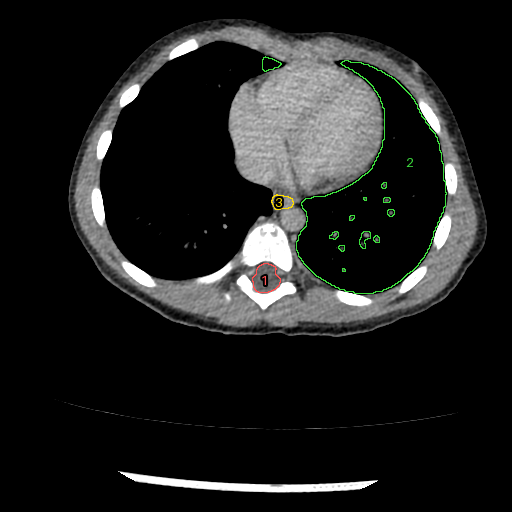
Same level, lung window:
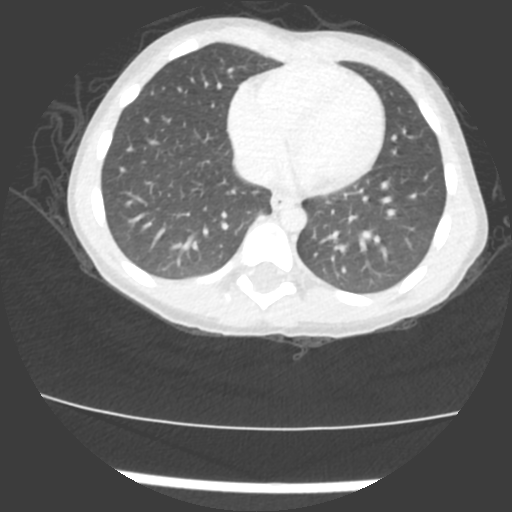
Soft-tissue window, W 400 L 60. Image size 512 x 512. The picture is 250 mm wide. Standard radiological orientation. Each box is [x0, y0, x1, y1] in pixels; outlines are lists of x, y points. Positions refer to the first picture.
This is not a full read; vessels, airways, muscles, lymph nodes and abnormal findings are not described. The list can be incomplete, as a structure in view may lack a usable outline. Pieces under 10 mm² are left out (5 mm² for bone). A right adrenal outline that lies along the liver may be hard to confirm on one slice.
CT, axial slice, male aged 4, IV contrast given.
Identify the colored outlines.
1: spinal canal
2: left lung
3: esophagus
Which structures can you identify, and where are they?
| Structure | Location |
|---|---|
| Spinal canal | [252, 263, 280, 292] |
| Right lung | outline 213,42 236,44 249,50 249,76 238,86 227,111 233,167 249,184 249,226 237,250 218,269 192,277 168,279 153,275 133,263 116,244 106,221 100,185 102,165 120,113 137,98 142,87 166,63 |
| Left lung | [262, 56, 281, 71]; outline 344,60 361,62 381,70 411,95 437,137 443,163 445,206 427,252 400,281 373,293 354,293 331,285 316,276 296,250 298,235 307,220 301,202 305,198 335,192 357,180 372,167 382,146 384,109 380,98 364,78 340,63 |
| Heart | outline 306,62 330,63 360,78 374,93 381,114 379,144 370,164 347,183 319,193 284,191 242,175 236,166 236,152 229,129 236,94 245,83 269,72 |
| Esophagus | [271, 194, 293, 209] |
| Bones | [91, 188, 104, 224]; [96, 130, 111, 159]; [120, 84, 138, 106]; [122, 262, 155, 286]; [169, 39, 197, 58]; outline 228,264 230,264 231,266 230,269 220,278 208,283 198,281 201,278 217,272; outline 242,275 245,275 248,278 252,284 252,290 257,293 266,294 274,291 283,282 289,282 295,288 295,291 293,293 283,295 263,309 245,293 237,283 238,278; [243, 223, 291, 271]; [336, 291, 371, 306]; [399, 266, 426, 292]; [420, 101, 440, 132]; [434, 215, 451, 248]; [445, 164, 457, 193] |
| Skin surface | outline 222,19 251,20 296,32 337,32 361,36 403,53 430,76 444,96 461,133 486,223 481,249 444,298 423,311 356,334 229,334 172,321 117,288 100,272 76,233 69,208 70,179 84,135 113,86 146,49 184,26 |